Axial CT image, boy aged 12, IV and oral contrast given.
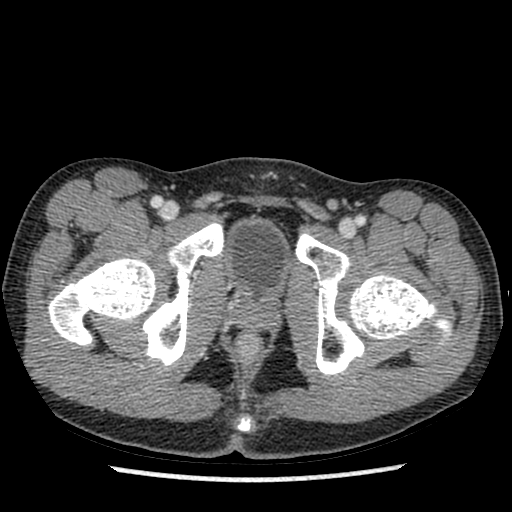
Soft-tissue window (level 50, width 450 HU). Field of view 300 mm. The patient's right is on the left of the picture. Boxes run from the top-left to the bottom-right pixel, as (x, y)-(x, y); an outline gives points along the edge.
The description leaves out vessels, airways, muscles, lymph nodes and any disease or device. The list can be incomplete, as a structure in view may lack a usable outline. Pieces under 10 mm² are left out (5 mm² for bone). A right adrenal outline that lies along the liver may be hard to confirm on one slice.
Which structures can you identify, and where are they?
Right proximal femur at outline (119, 258) (139, 260) (151, 272) (156, 288) (150, 305) (129, 318) (112, 317) (87, 310) (82, 315) (81, 322) (90, 340) (84, 344) (70, 341) (52, 322) (49, 314) (51, 301) (64, 288); about 18.0 cm² on this slice. Urinary bladder: outline (247, 216) (263, 218) (270, 222) (282, 234) (289, 249) (290, 262) (285, 287) (278, 295) (259, 296) (245, 293) (235, 286) (226, 274) (227, 233) (237, 221); about 14.8 cm² on this slice. Rectum: (233, 329)-(262, 361); about 2.6 cm² on this slice. Left proximal femur at outline (378, 275) (408, 283) (432, 304) (437, 318) (446, 319) (452, 324) (452, 330) (443, 331) (423, 321) (411, 331) (389, 339) (379, 339) (362, 333) (352, 319) (351, 299) (362, 283); about 14.5 cm² on this slice. Other bones at outline (212, 223) (221, 226) (223, 246) (214, 256) (200, 255) (187, 275) (190, 290) (187, 297) (190, 305) (186, 318) (184, 350) (175, 361) (165, 365) (159, 358) (152, 358) (146, 354) (148, 341) (147, 334) (142, 329) (143, 324) (162, 304) (173, 301) (179, 291) (178, 267) (171, 263) (169, 253) (182, 240); outline (305, 233) (343, 253) (349, 262) (344, 275) (337, 282) (334, 313) (361, 341) (364, 351) (361, 356) (351, 360) (342, 372) (336, 374) (323, 373) (315, 361) (318, 339) (317, 302) (321, 286) (314, 268) (300, 261) (296, 255) (300, 236). The outer skin contour is at outline (100, 157) (136, 160) (165, 170) (182, 170) (228, 158) (278, 158) (356, 182) (404, 178) (428, 182) (447, 190) (466, 206) (481, 227) (493, 253) (501, 289) (501, 325) (477, 383) (454, 406) (387, 439) (340, 453) (281, 461) (257, 461) (237, 455) (193, 459) (152, 453) (106, 441) (70, 425) (53, 411) (25, 366) (1, 298) (1, 274) (22, 214) (38, 188) (59, 169) (80, 160).